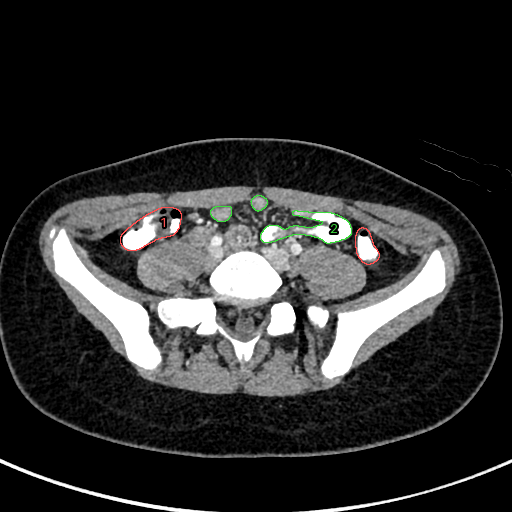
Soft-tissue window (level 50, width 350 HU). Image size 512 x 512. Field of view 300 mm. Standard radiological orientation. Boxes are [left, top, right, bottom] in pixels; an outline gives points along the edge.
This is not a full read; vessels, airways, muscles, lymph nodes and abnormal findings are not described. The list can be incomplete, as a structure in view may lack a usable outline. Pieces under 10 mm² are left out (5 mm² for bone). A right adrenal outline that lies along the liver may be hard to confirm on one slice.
Axial CT, girl, 12 years old, with contrast.
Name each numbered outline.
1: large intestine
2: small intestine
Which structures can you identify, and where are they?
[{"structure": "small intestine", "location": ["[210, 206, 231, 221]", "[250, 195, 267, 211]", "outline 294,210 331,212 337,214 349,222 351,234 345,239 330,243 326,243 317,237 304,234 293,234 271,242 263,242 260,239 261,232 268,225 278,225 285,229 293,225 312,227 322,222 293,215 292,211"], "area": "7.8 cm²"},
{"structure": "large intestine", "location": ["[120, 207, 181, 250]", "[355, 227, 379, 264]"], "area": "8.0 cm²"},
{"structure": "bones", "location": ["outline 62,229 75,254 97,280 118,295 138,303 146,311 149,322 148,333 160,356 160,361 154,368 146,369 130,360 116,327 82,293 56,272 53,242", "outline 175,298 186,298 190,300 209,298 215,307 215,322 228,337 218,329 209,334 198,333 197,330 200,325 199,323 192,327 187,325 178,325 174,327 169,326 160,317 158,305 164,300", "outline 241,251 253,252 263,257 279,276 281,284 268,297 246,299 222,294 217,292 211,284 210,278 214,270 230,255", "outline 256,337 258,338 253,345 250,357 247,360 243,356 240,359 238,358 234,345 230,338 245,343", "[267, 302, 295, 335]", "[308, 306, 328, 327]", "outline 436,250 444,263 443,289 409,307 373,331 360,345 351,365 344,373 331,378 325,376 322,365 336,338 338,315 366,308 396,294 417,276"]},
{"structure": "skin surface", "location": ["outline 232,137 302,140 344,150 435,192 458,208 473,224 495,267 501,293 503,327 499,350 488,376 472,399 452,418 416,437 355,453 317,457 207,458 137,449 90,437 46,416 20,392 1,357 0,255 1,246 27,205 51,184 90,168 184,142"]}]